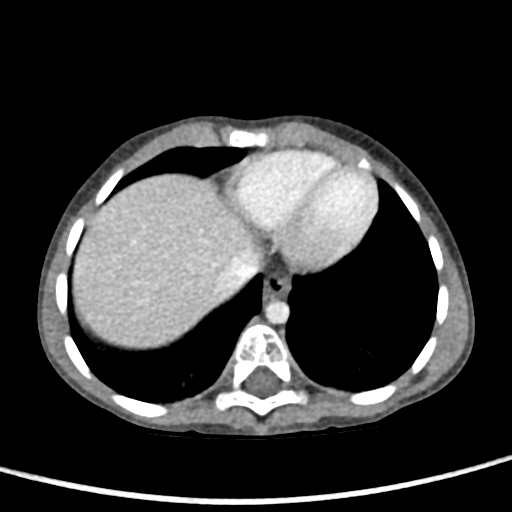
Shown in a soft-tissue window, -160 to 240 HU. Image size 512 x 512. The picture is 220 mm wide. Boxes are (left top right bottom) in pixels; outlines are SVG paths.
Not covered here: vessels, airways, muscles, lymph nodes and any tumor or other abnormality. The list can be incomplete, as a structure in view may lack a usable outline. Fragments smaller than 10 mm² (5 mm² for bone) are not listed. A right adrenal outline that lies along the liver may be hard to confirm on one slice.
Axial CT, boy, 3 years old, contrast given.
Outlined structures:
The vertebral canal is at (247 370 277 397). Right lung: outline M248 299L251 314L241 326L221 370L205 386L198 385L191 389L188 383L191 380L198 381L196 374L190 369L185 373L177 370L171 374L169 386L153 389L143 398L132 397L103 381L87 363L77 342L78 336L92 352L117 362L138 365L142 369L167 365L179 360L217 320L236 310Z; outline M178 148H236L240 151L241 155L235 161L218 167L206 175L177 169L173 171H159L138 177L124 185H120L128 175L166 152Z; area 13.4 cm². Left lung: outline M381 182L397 195L427 245L437 283L431 328L415 358L398 375L384 383H367L352 388L335 383L332 378L327 382L319 381L302 368L286 336L292 315L294 287L300 280H327V276H331L330 283L322 289L326 300L325 312L337 334L348 327L344 323L348 316L365 313L384 298L382 291L373 293L360 287H344L346 279L358 271L372 278L374 270L387 256L384 247L366 244L380 211Z with a hole M349 333L376 354L372 371L368 368L371 360L364 355L362 372L357 373V350Z; area 28.1 cm². Heart at outline M280 149L321 152L373 177L376 210L356 243L336 247L277 237L255 229L238 213L230 200L234 174L251 157Z; area 21.0 cm². Esophagus at (263 273 289 300); area 1.1 cm². Liver at outline M168 174L214 181L218 193L260 238L264 264L258 267L237 255L233 256L213 286L212 294L218 303L172 341L141 349L106 343L91 334L76 315L72 282L78 247L93 218L116 194L143 180Z; outline M274 238L285 242L306 246L330 249H347V251L329 265L321 269L309 272H297L290 268L287 264L277 248L273 240Z; area 45.0 cm². The stomach is at (332 259 396 307); area 4.1 cm². The bone is at (56 274 67 312); (65 337 89 377); (66 219 83 254); outline M119 170H121L122 173L114 186L106 197L102 201L97 203L96 198L102 187Z; outline M114 396H123L133 400L160 406L165 410V412L158 416H143L136 414L117 403L113 397Z; outline M235 389L246 394L252 395L261 400L274 396L282 391L290 390L296 393H300L303 398L297 402H289L277 405L264 414H260L247 406L237 404L220 409L216 403L218 397Z; (230 131 266 146); (234 325 289 387); (352 386 394 404); outline M396 186L402 189L416 205L419 213L418 220L413 216L402 200L396 189Z; (413 338 435 372); (429 237 442 269); (437 286 448 322). Body surface (skin): outline M292 114L336 120L366 133L391 151L432 198L459 250L473 304V342L458 373L431 395L372 423L347 430L272 439H222L158 432L118 417L77 392L60 376L45 353L38 330L37 297L51 238L78 189L118 147L153 128L201 115L258 118Z.